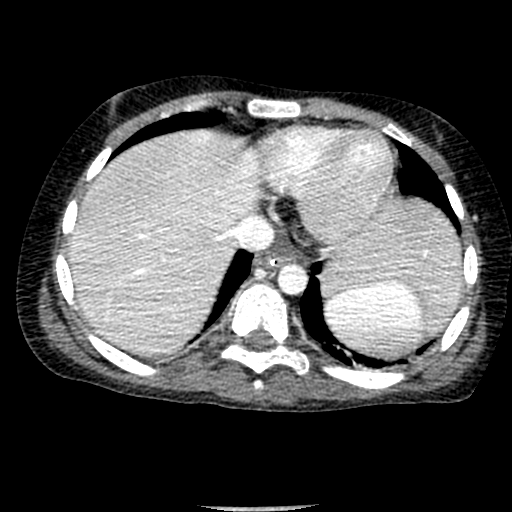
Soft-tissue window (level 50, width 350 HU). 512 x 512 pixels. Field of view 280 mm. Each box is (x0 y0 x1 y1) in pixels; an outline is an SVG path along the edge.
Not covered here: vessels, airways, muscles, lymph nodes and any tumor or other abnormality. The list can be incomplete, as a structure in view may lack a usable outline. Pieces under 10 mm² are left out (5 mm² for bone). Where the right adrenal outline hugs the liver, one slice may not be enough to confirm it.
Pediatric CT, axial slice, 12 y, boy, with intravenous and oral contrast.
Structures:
- Liver: outline M192 128L218 129L250 141L258 168L260 203L243 219L237 250L226 267L215 299L195 337L176 353L151 358L115 344L86 320L76 298L70 245L84 198L114 158L146 140Z; outline M401 195L418 196L436 205L451 222L460 243L461 275L455 309L446 325L427 344L424 342L427 326L420 293L402 279H369L341 289L324 300L321 293L323 266L329 254L385 201Z
- Right lung: outline M184 112H197L207 116H211L215 119L214 121L206 125L183 127L172 131H166L142 139L126 147L123 146L128 139L146 126Z; outline M240 250H243L251 255L249 272L233 292L221 312L215 318H212L214 307L218 300V296L224 283V280L234 261L237 252Z
- Spinal canal: (246 329 271 350)
- Heart: outline M289 124L366 125L381 132L391 148L393 170L380 200L354 231L334 245L312 238L302 223L298 207L276 195L265 181L260 163V144L268 134Z
- Esophagus: (269 257 277 267)
- Left lung: outline M315 264L319 266V270L314 274V276L317 279L319 285L318 288L323 321L336 342L333 345L337 350H340L343 353L344 359L335 357L329 353L323 347V344L309 333L302 320L300 312V300L308 286V282L312 274V267Z; (363 358 379 365); outline M399 144H403L413 150L433 171L443 186L449 205L455 215L456 220L454 222L433 202L420 195L404 193L400 189L399 175L402 168V161L398 150Z
- Stomach: outline M388 280L408 285L417 296L423 320V335L418 345L397 357H377L341 343L326 323L323 311L325 302L343 291Z
- Bones: outline M60 255L65 260L70 271L73 288L71 303L64 297L57 277L55 265L57 258Z; (62 201 77 232); (87 148 110 179); outline M90 336L96 337L139 363L151 368L154 371L149 375H140L120 367L109 360L96 349L90 340Z; (187 102 203 110); outline M231 345L237 346L248 352L257 353H268L280 346L289 352L299 351L305 356L308 361V371L301 374L292 366L279 362L273 363L260 372H257L238 360L222 356V353Z; (232 284 287 341); (248 100 299 117); (325 368 401 388); (383 124 410 144); outline M464 307L467 308L468 311V317L466 319V322L454 341L447 348L442 349V339L445 331L453 318Z; (446 185 463 217); (463 246 477 283)
- Skin surface: outline M188 75L227 76L301 90L390 96L436 113L471 143L489 171L510 217L511 270L510 296L493 350L467 396L450 403L372 405L317 412L254 411L125 395L62 377L36 357L18 320L16 276L24 230L48 170L69 136L105 100L134 86Z